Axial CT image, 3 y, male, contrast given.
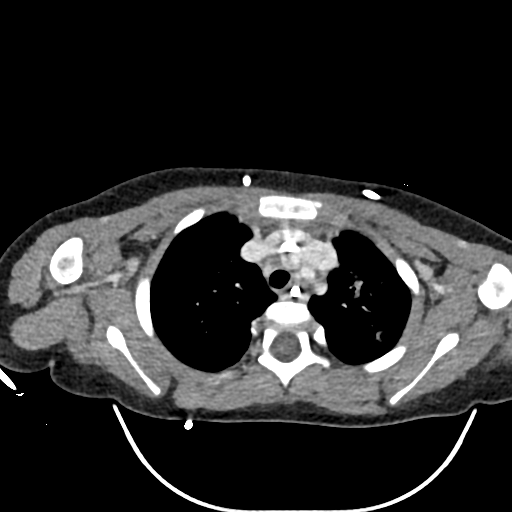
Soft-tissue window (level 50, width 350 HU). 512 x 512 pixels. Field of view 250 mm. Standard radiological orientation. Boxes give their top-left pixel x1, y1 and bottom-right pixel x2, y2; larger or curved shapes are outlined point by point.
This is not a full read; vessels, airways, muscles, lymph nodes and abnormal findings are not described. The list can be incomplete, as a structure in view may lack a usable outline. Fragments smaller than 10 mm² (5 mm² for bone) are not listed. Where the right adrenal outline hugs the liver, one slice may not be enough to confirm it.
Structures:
- Right lung: outline [215, 214, 234, 218, 249, 230, 251, 235, 239, 247, 238, 255, 259, 269, 274, 299, 249, 322, 249, 342, 240, 357, 222, 369, 207, 371, 179, 359, 161, 339, 152, 320, 150, 290, 156, 271, 174, 239]
- Spinal canal: outline [283, 333, 292, 334, 296, 337, 298, 341, 297, 354, 294, 358, 290, 360, 281, 360, 274, 353, 274, 341, 279, 335]
- Esophagus: outline [295, 282, 300, 282, 307, 286, 309, 291, 307, 297, 302, 301, 283, 299, 280, 296, 280, 293, 288, 285]
- Left lung: outline [346, 231, 354, 232, 373, 244, 392, 265, 410, 298, 407, 319, 394, 345, 382, 355, 361, 363, 348, 363, 331, 351, 324, 327, 308, 307, 313, 296, 327, 292, 328, 276, 341, 267, 334, 240] with a hole [356, 276, 364, 282, 357, 297, 350, 287]
- Bones: outline [72, 238, 77, 238, 81, 241, 81, 272, 79, 276, 73, 281, 68, 283, 61, 283, 52, 275, 50, 270, 50, 261, 56, 250, 62, 244]; outline [110, 327, 116, 328, 121, 333, 131, 358, 138, 368, 142, 371, 143, 374, 158, 388, 157, 392, 154, 392, 149, 387, 145, 380, 132, 365, 129, 359, 119, 349, 109, 342, 107, 338, 107, 331]; outline [143, 281, 146, 281, 149, 287, 149, 316, 151, 322, 150, 333, 147, 333, 142, 327, 136, 311, 136, 292, 139, 285]; x1=176 y1=210 x2=202 y2=230; outline [268, 329, 272, 329, 275, 332, 275, 335, 267, 351, 278, 361, 288, 363, 298, 357, 302, 350, 298, 336, 301, 332, 303, 332, 307, 335, 309, 347, 312, 353, 317, 357, 325, 360, 327, 362, 327, 365, 318, 362, 311, 363, 294, 374, 286, 382, 284, 382, 272, 370, 259, 361, 260, 356, 264, 352, 264, 334]; outline [268, 196, 282, 196, 308, 200, 317, 203, 318, 206, 315, 211, 315, 215, 308, 219, 264, 215, 260, 211, 260, 201, 262, 198]; outline [278, 302, 293, 302, 302, 304, 307, 310, 308, 317, 303, 321, 297, 323, 280, 323, 267, 315, 267, 310, 273, 304]; x1=314 y1=328 x2=324 y2=342; outline [398, 347, 402, 347, 404, 351, 402, 355, 394, 363, 378, 371, 370, 371, 367, 369, 367, 366, 370, 363]; outline [449, 334, 455, 334, 457, 336, 457, 342, 455, 345, 438, 357, 429, 366, 421, 377, 395, 402, 393, 402, 391, 400, 392, 397, 415, 380, 431, 361, 439, 343, 445, 336]; x1=396 y1=260 x2=417 y2=290; outline [496, 264, 504, 266, 510, 272, 511, 295, 510, 301, 502, 307, 494, 309, 488, 307, 482, 302, 478, 294, 478, 290, 488, 277, 492, 267]
- Skin surface: outline [178, 166, 271, 168, 385, 184, 420, 194, 510, 236, 510, 401, 474, 403, 452, 417, 435, 416, 377, 427, 328, 427, 287, 422, 195, 423, 134, 415, 111, 399, 77, 395, 55, 383, 47, 369, 32, 373, 1, 373, 1, 250, 31, 224, 55, 210, 129, 178]